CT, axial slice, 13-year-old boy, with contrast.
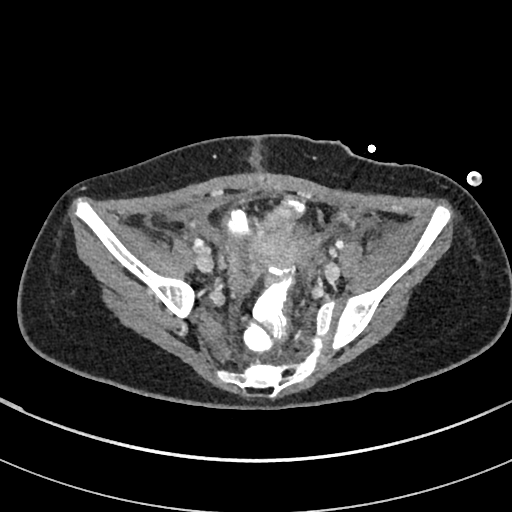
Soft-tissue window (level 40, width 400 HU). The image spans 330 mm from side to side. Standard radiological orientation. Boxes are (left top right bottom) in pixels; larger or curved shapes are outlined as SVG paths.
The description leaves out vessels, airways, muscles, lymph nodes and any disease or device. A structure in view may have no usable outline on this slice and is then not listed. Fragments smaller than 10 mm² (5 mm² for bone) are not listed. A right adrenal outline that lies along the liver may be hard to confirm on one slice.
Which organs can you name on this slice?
Small intestine, rectum and urinary bladder.
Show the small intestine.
Outline M284 198H291L300 202L305 207L304 212L298 217L281 225L262 239L254 241L235 237L227 232L222 225L223 217L230 209L238 208L244 211L248 217L252 215L261 219Z.
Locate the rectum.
Outline M289 264L294 265L295 275L291 291V321L287 336L278 347L270 351H253L244 343V332L250 323L254 306L263 291L266 272L271 267L279 268Z.
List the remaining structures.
- Urinary bladder: outline M297 228L303 231V235L294 257L290 261L282 265H268L265 262L264 256L274 253L289 234Z
- Bones: outline M81 202L89 205L136 259L156 274L181 280L191 288L193 291V302L185 316L179 317L171 311L143 280L112 254L95 232L77 214L78 205Z; outline M317 338L321 341V346L311 372L303 379L284 386L276 393H274V388L270 385L262 387L248 385L242 387L233 381L224 380L219 375L221 372H225L234 380L242 383L245 381V372L252 366L260 364L280 367L282 369L280 372L281 378L279 384H285L294 375L298 367L313 352L315 348L314 341Z; (318 303 333 335); outline M438 207L446 209L449 217L429 247L391 285L378 302L365 327L353 339L335 348L333 346L334 337L340 317L348 301L354 296L375 289L408 260Z
- Skin surface: outline M249 134H293L336 141L359 157L379 163L423 167L463 187L481 207L510 257V325L481 354L434 377L353 401L277 411L210 409L152 399L76 375L40 356L20 330L17 297L30 250L57 201L73 186L89 178L195 142Z